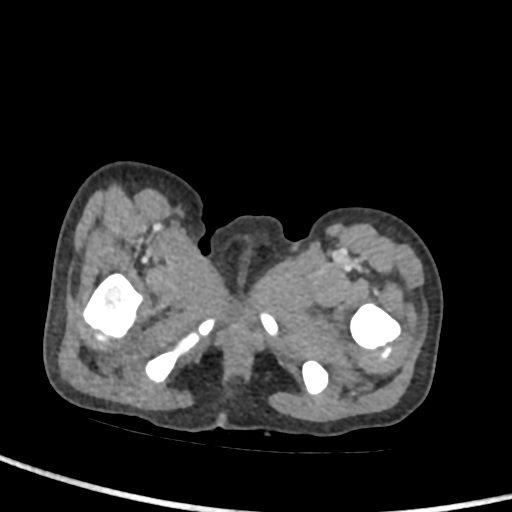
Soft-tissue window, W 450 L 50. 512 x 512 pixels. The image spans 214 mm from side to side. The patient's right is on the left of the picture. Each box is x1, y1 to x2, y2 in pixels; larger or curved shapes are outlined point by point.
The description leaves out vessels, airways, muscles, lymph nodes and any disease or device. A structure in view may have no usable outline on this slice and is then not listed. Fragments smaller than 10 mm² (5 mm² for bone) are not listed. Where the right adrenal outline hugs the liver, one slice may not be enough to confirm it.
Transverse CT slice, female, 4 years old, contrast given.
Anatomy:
- Right proximal femur: outline [115, 273, 121, 274, 133, 289, 142, 296, 142, 300, 136, 308, 133, 323, 122, 337, 108, 336, 103, 340, 98, 340, 95, 337, 94, 329, 84, 320, 83, 313, 96, 288, 107, 277]
- Left proximal femur: x1=350 y1=302 x2=401 y2=348; x1=381 y1=346 x2=391 y2=358
- Other bones: outline [192, 333, 195, 333, 198, 336, 198, 340, 176, 358, 173, 367, 164, 379, 158, 382, 151, 379, 146, 373, 145, 369, 148, 362, 164, 353, 173, 351, 183, 339]; x1=198 y1=319 x2=213 y2=335; x1=261 y1=313 x2=277 y2=335; x1=302 y1=360 x2=327 y2=394
- Skin surface: outline [118, 161, 158, 166, 177, 175, 194, 190, 202, 206, 200, 220, 205, 230, 197, 247, 204, 256, 211, 252, 211, 238, 216, 230, 244, 216, 264, 216, 275, 221, 282, 227, 282, 234, 293, 243, 304, 239, 324, 214, 344, 207, 374, 208, 405, 222, 431, 254, 443, 298, 435, 370, 423, 400, 404, 418, 389, 425, 332, 437, 310, 437, 303, 433, 272, 433, 265, 429, 178, 432, 137, 419, 84, 409, 63, 398, 51, 384, 43, 360, 44, 323, 56, 243, 66, 211, 80, 186, 99, 168]